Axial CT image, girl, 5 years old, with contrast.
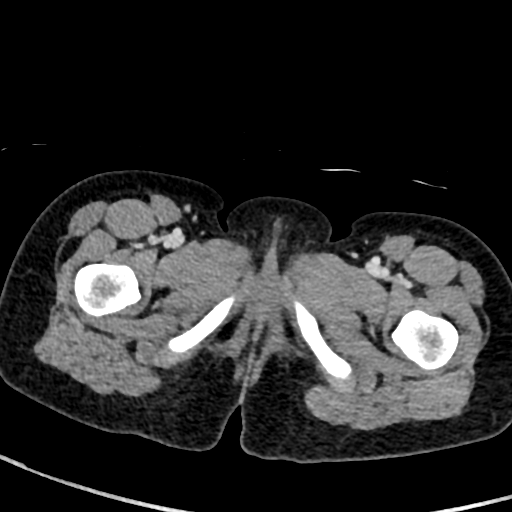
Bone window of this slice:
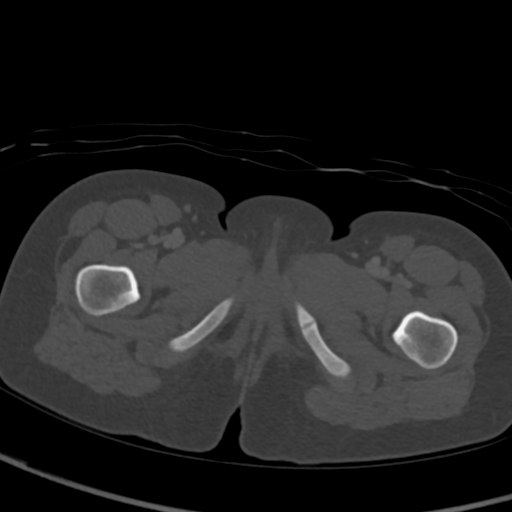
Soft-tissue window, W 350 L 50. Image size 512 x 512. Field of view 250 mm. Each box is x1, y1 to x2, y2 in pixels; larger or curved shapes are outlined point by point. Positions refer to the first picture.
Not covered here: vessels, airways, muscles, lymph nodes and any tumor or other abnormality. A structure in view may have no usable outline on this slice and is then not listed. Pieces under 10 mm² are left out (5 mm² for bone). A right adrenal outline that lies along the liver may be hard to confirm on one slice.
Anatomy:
Right proximal femur: outline [90, 265, 128, 267, 135, 277, 140, 297, 133, 303, 103, 315, 97, 316, 87, 313, 76, 298, 75, 280, 78, 272]; about 6.4 cm² on this slice
Left proximal femur: outline [417, 310, 429, 316, 446, 320, 457, 332, 457, 344, 452, 354, 445, 362, 433, 368, 419, 365, 392, 338, 392, 334, 402, 318, 406, 314]; about 6.4 cm² on this slice
Other bones: outline [226, 299, 231, 299, 231, 304, 227, 313, 209, 333, 197, 343, 183, 351, 175, 351, 170, 347, 171, 340, 191, 329, 199, 323, 218, 304]; outline [298, 304, 301, 305, 313, 317, 318, 331, 326, 345, 349, 366, 349, 372, 344, 377, 337, 377, 330, 373, 324, 367, 305, 339, 298, 323, 296, 313, 296, 306]
Outer skin contour: outline [114, 170, 148, 170, 190, 178, 210, 187, 229, 203, 261, 196, 293, 198, 317, 208, 338, 229, 346, 228, 367, 214, 382, 211, 429, 214, 468, 229, 510, 271, 510, 428, 477, 443, 419, 455, 301, 464, 255, 457, 245, 450, 232, 431, 207, 449, 189, 451, 93, 429, 1, 383, 1, 279, 31, 225, 52, 200, 85, 178]